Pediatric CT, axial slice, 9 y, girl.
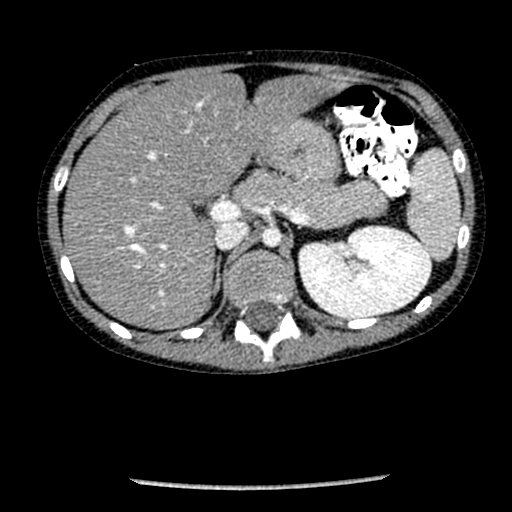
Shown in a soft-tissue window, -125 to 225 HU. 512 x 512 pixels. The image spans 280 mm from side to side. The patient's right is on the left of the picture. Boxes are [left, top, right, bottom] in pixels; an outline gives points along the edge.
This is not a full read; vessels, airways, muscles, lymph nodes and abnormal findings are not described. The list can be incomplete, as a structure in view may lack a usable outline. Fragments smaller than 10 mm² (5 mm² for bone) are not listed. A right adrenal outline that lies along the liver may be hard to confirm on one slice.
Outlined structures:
| Organ or tissue | Where |
|---|---|
| Spinal canal | [247, 300, 279, 329] |
| Liver | outline 214,73 238,75 243,80 245,99 249,103 259,85 282,76 309,75 347,85 308,109 273,121 259,134 253,154 228,188 210,197 188,202 195,214 210,224 214,235 211,300 207,310 197,319 178,327 156,329 134,325 101,307 87,293 68,259 63,231 68,183 90,141 128,103 166,82 |
| Spleen | outline 433,148 442,150 449,161 457,188 460,212 453,247 448,256 441,261 432,257 407,221 408,204 412,198 409,185 412,171 422,154 |
| Stomach | outline 292,116 310,120 333,137 341,160 339,173 334,179 321,182 301,180 275,169 260,156 258,142 262,134 278,120 |
| Pancreas | outline 256,169 301,182 333,186 356,180 368,181 383,194 387,209 379,217 358,218 339,227 313,227 308,216 298,207 271,202 246,205 233,198 232,189 |
| Large intestine | outline 353,84 364,84 382,97 401,100 412,112 418,141 406,162 409,170 407,188 399,197 389,197 373,181 354,176 346,168 339,142 343,127 334,114 333,100 |
| Right adrenal gland | [213, 255, 221, 295] |
| Left kidney | outline 367,226 383,226 409,234 429,257 429,277 410,301 391,311 361,317 332,314 323,309 306,288 299,269 299,251 305,244 322,243 336,252 352,271 363,271 372,265 358,257 347,242 353,232 |
| Bones | [54, 170, 67, 190]; [60, 256, 73, 281]; [110, 322, 131, 338]; [181, 327, 202, 338]; outline 288,313 291,316 299,334 295,338 291,335 278,341 272,347 271,355 268,360 264,360 264,351 259,345 251,342 242,342 236,339 235,329 237,323 240,321 247,327 251,335 253,334 257,336 262,342 266,344 269,341 270,337 279,330 282,320; [348, 317, 375, 328]; [415, 296, 431, 312]; [453, 149, 465, 171]; [457, 226, 469, 247] |
| Skin surface | outline 256,49 333,50 379,58 412,73 445,101 465,128 483,177 485,236 473,280 451,313 429,331 392,347 339,361 276,373 228,375 173,369 114,353 96,343 71,321 50,283 37,225 38,190 48,158 69,126 98,93 132,66 171,56 |